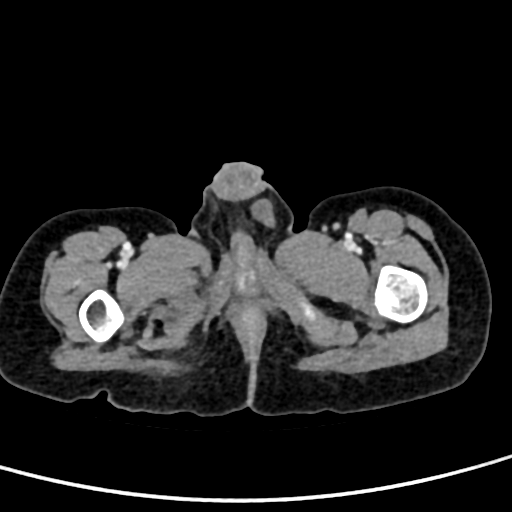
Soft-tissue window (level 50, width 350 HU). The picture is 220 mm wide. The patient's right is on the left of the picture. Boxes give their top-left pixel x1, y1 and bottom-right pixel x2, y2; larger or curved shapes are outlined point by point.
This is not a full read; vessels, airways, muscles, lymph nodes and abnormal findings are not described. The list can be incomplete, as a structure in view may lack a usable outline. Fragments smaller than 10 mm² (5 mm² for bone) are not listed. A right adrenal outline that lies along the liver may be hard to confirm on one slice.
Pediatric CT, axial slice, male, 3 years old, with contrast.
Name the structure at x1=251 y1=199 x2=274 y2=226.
Gonad (testis).
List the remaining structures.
Right proximal femur: x1=78 y1=290 x2=123 y2=341
Left proximal femur: x1=375 y1=266 x2=427 y2=322
Skin surface: outline [234, 163, 245, 163, 258, 169, 300, 214, 332, 196, 373, 187, 411, 190, 448, 213, 475, 244, 491, 291, 488, 338, 472, 373, 448, 391, 400, 405, 360, 413, 290, 416, 248, 412, 218, 417, 144, 414, 126, 411, 98, 399, 55, 401, 1, 381, 1, 277, 37, 228, 71, 210, 107, 207, 146, 208, 175, 221, 184, 221, 195, 211, 214, 176]